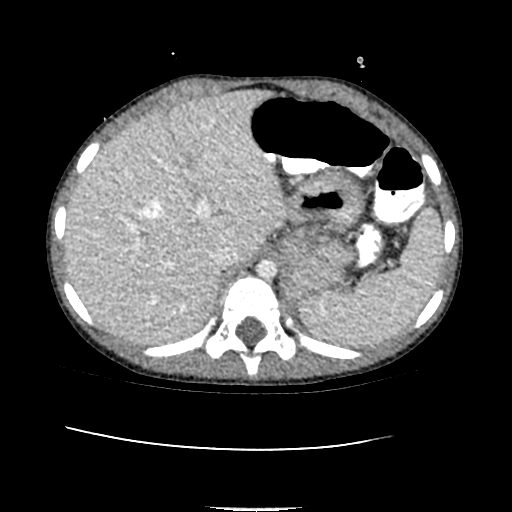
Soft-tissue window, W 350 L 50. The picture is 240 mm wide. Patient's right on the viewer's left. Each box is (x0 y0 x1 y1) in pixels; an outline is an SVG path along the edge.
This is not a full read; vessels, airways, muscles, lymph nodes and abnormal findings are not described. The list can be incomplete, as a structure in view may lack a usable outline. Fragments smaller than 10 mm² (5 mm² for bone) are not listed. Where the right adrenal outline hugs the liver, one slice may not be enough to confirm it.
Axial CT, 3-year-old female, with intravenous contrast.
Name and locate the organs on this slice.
Liver: outline M254 89L275 93L253 107L247 126L256 149L277 178L284 201L283 224L269 234L256 251L223 270L209 315L191 333L158 343L136 342L116 335L82 301L67 268L66 218L71 198L83 174L112 138L150 113L187 100Z. Vertebral canal: (236 317 263 343). Large bowel: outline M281 95L337 101L376 124L394 141L410 150L419 161L425 178L426 198L421 208L406 221L381 223L374 218L372 211L375 192L372 177L363 179L338 168L294 175L287 173L278 163L269 161L256 145L249 121L260 102Z; (354 223 383 269). Stomach: outline M287 236L309 241L313 246L314 252L320 258L336 264L345 271V279L336 285L314 291L299 299L288 300L284 291L287 265L277 247L279 240Z; outline M324 172L348 174L358 182L363 191L364 205L360 215L347 230L342 232L331 229L327 220H311L295 224L288 219L286 214V202L292 192L305 180Z. Spleen at outline M426 207L434 208L439 214L443 245L435 285L420 310L397 332L374 343L350 345L316 337L300 319L298 302L318 294L350 292L363 279L398 268L412 224Z. The pancreas is at (314 236 355 265). Bone at (54 207 66 238); (64 283 91 323); (77 144 98 172); outline M212 318L214 319V321L209 327L201 345L179 354L168 356H153L145 352L149 348L166 345L169 343H175L195 335L200 332Z; outline M247 277L259 279L270 287L278 304L276 308L279 312L278 322L283 332L295 344V351L291 357L284 359L274 350L260 352L254 350L267 335L266 327L254 315L245 316L234 330L235 335L245 346V351L227 349L218 357H212L208 353L207 341L217 332L224 320L222 316L224 303L230 288L238 280Z; (241 355 259 374); outline M301 334L314 340L351 350L358 353L359 355L353 358H336L315 352L302 344L300 340Z; (416 291 442 326); (422 155 440 184); (444 221 454 251). Body surface (skin) at outline M191 74L323 76L345 80L383 100L424 137L441 162L455 193L463 245L460 272L451 302L434 329L413 349L374 371L324 383L232 387L179 383L139 375L100 353L77 332L58 302L48 270L46 229L58 182L82 143L107 117L143 92Z.